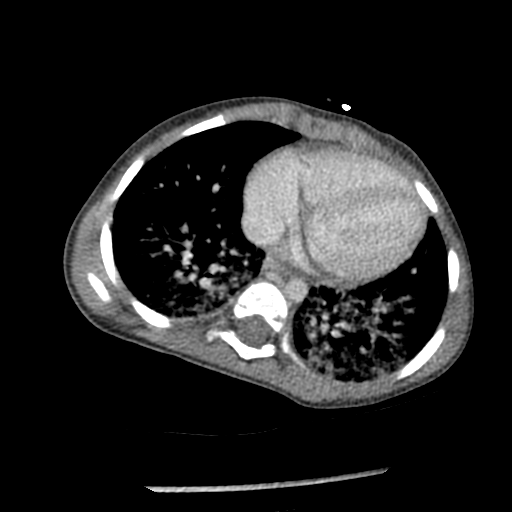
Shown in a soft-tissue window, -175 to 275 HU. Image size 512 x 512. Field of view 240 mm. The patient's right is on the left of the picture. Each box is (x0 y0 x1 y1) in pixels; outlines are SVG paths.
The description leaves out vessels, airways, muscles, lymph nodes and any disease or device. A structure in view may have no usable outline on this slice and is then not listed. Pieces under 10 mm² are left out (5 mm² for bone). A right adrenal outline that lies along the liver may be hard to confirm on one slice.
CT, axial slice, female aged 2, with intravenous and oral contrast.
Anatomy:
The right lung is at outline M239 118L268 119L291 126L299 134L296 143L263 160L245 187L243 229L265 253L261 271L212 313L196 318L168 317L137 300L124 287L113 256L110 230L113 207L145 160L156 151L181 137Z. The spinal canal is at (237 315 269 346). The heart is at outline M297 143H314L366 154L397 171L412 185L423 204L426 219L419 241L401 262L369 277H326L288 264L246 234L244 202L251 171L272 152Z. The esophagus is at (261 261 294 288). Left lung: outline M429 218L436 220L447 242L449 301L439 325L422 348L396 370L360 383L335 379L301 358L291 343V319L308 290L318 285L347 288L388 272L410 255Z. Bones at (88 273 109 300); outline M105 223H107V228L110 233L112 260L115 270V282L108 277L101 257L100 237L102 233V227Z; outline M139 158L141 159V166L122 192L117 197L111 200L110 196L115 191L125 172Z; (133 301 167 328); (184 115 225 133); outline M210 330L218 333L232 332L243 344L256 349H260L263 346L270 344L273 346L274 352L269 356L252 357L246 359L242 357L219 334L209 340L207 334Z; outline M261 282L274 286L285 300L287 306V313L285 317L282 318L278 315L273 318L276 322H280L282 324L278 331H276L260 314L237 317L234 312V308L240 296L251 285Z; (281 334 288 351); outline M439 330L443 331L444 337L437 349L415 371L408 375L400 376L404 368L423 349Z; (415 182 437 211); (448 251 459 290). The skin surface is at outline M246 97L284 98L352 116L403 142L429 170L460 231L473 284V318L469 336L459 356L441 375L416 389L378 403L343 409H317L116 337L94 325L78 308L65 279V244L78 212L106 172L134 142L161 122L205 104Z.